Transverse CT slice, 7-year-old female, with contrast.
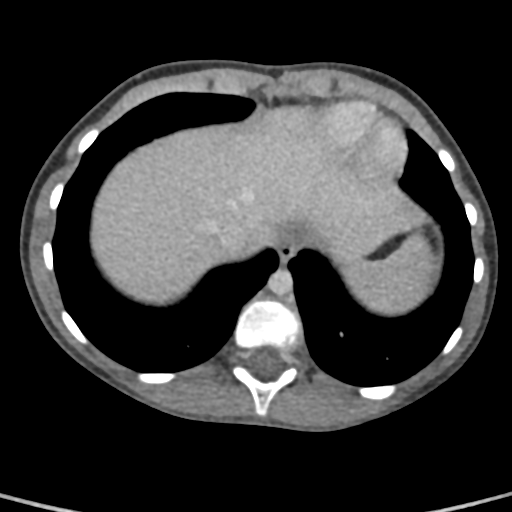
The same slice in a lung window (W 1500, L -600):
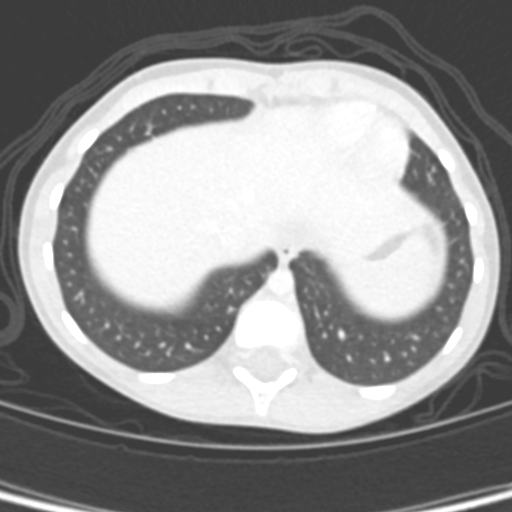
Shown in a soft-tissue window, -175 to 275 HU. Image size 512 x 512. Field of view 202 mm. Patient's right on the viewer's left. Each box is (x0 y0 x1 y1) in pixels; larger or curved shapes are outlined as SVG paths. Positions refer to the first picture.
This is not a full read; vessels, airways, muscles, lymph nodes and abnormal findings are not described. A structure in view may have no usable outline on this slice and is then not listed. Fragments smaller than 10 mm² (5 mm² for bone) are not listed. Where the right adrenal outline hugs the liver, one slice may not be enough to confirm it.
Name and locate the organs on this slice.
[{"structure": "vertebral canal", "location": ["(249 348 282 377)"]},
{"structure": "right lung", "location": ["outline M166 94L237 96L251 101L253 106L240 119L188 125L152 137L128 149L109 168L93 195L87 219V252L97 275L119 297L132 304L171 311L183 305L217 268L250 262L267 250L275 253L277 265L241 305L229 336L211 356L176 371H139L115 360L96 346L68 312L54 268L52 242L64 189L84 153L124 115Z"], "area": "area 34.1 cm²"},
{"structure": "left lung", "location": ["outline M410 133L432 150L447 171L463 207L473 255L471 285L459 321L434 357L414 373L393 383L355 385L323 369L312 356L289 264L303 250L316 254L327 263L346 296L362 312L382 320L405 318L436 295L446 266V236L442 223L401 185L410 155Z"], "area": "area 26.6 cm²"},
{"structure": "heart", "location": ["outline M348 100L375 104L387 111L399 125L404 141V161L401 170L393 177L376 183L350 179L326 165L307 146L303 128L308 116L321 106Z"], "area": "area 10.2 cm²"},
{"structure": "esophagus", "location": ["(279 231 296 259)"]},
{"structure": "liver", "location": ["outline M281 106L307 109L301 127L303 142L322 165L357 184L393 185L423 214V224L395 233L365 255L342 262L311 220L291 215L280 222L274 237L263 246L245 255L213 263L171 301H146L118 286L101 267L92 244L94 208L104 184L118 164L141 148L174 134L249 128Z"], "area": "area 54.8 cm²"},
{"structure": "spleen", "location": ["outline M415 230L424 234L433 255V270L427 292L417 304L400 313H381L366 307L351 291L340 268L359 260H382L388 257Z"], "area": "area 7.5 cm²"},
{"structure": "bone", "location": ["(43 243 52 269)", "(50 184 62 208)", "(62 312 85 342)", "(78 130 97 152)", "(140 374 173 383)", "outline M238 367L244 369L254 379L263 384L276 382L285 371L292 368L296 371V373L289 382L283 385L275 392L267 403L265 412L261 414L258 413L256 410V403L252 392L234 373V369Z", "(236 301 298 347)", "(360 386 393 399)", "(439 150 454 170)", "(444 328 461 352)", "(465 203 476 224)", "(474 258 483 281)"]},
{"structure": "body surface (skin)", "location": ["outline M206 58L261 64L341 62L370 68L410 88L445 127L469 165L487 203L497 244V279L489 317L477 344L464 362L436 387L386 415L333 431H296L198 421L155 409L117 389L77 361L46 328L26 286L20 261L22 216L40 169L60 141L117 86L155 66Z"]}]